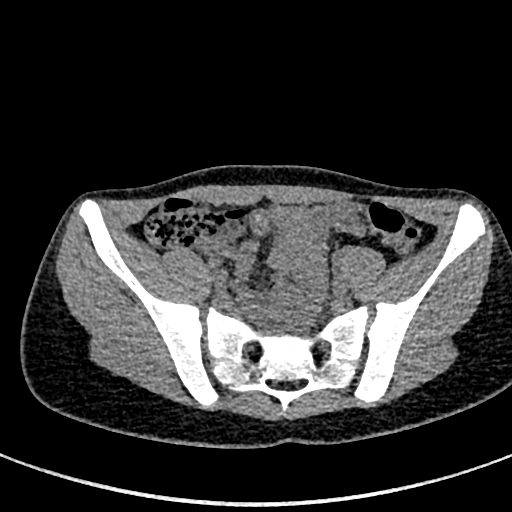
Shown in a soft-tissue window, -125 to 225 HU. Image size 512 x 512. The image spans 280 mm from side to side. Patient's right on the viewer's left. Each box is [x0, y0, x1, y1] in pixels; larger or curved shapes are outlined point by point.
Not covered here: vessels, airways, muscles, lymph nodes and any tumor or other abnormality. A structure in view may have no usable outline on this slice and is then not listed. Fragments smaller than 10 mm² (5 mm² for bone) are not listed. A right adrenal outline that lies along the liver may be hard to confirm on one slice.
Transverse CT slice, 13-year-old girl.
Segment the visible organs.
The large intestine is at outline 173,196 217,206 243,208 247,211 247,231 216,253 201,253 182,247 159,248 144,236 143,224 163,200; outline 374,200 382,201 402,211 421,230 421,235 413,251 399,254 389,245 383,244 376,235 357,235 336,229 341,224 362,220 366,216 368,203; 20.6 cm². Small intestine at outline 358,202 364,205 360,218 336,223 328,230 327,298 320,318 308,331 263,331 216,305 204,256 222,254 245,238 250,233 250,212 254,208 270,204; 39.3 cm². Bones: outline 86,200 98,206 120,257 149,294 162,301 197,308 201,325 201,363 217,395 210,404 205,405 193,396 182,381 168,347 143,302 99,256 88,226 79,212; outline 364,306 367,317 358,357 337,358 339,362 353,367 352,375 342,387 304,392 290,400 284,409 278,397 260,389 233,389 214,372 224,357 214,356 208,346 207,317 210,308 248,327 259,328 261,337 287,336 310,341 308,350 313,364 321,366 332,358 332,345 320,334 333,319 with a hole 252,338 258,339 264,347 264,355 259,361 240,357 242,344 with a hole 276,376 305,377 309,382 297,391 278,391 264,383 266,378; outline 466,204 479,213 484,232 442,269 419,302 406,328 392,375 383,394 373,401 357,397 355,392 368,359 368,332 377,314 376,305 381,302 396,305 419,291 444,256 460,208. Skin surface: outline 234,164 311,166 393,186 452,188 480,199 510,239 510,389 459,414 391,435 336,445 283,445 265,449 212,449 139,439 80,423 42,404 23,376 20,330 36,271 66,209 78,197 91,191 143,186 203,168.